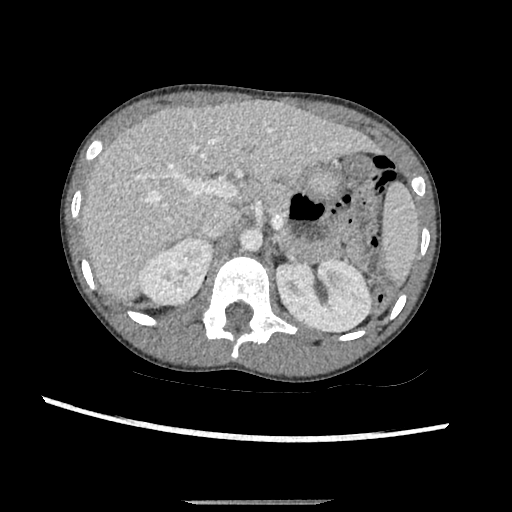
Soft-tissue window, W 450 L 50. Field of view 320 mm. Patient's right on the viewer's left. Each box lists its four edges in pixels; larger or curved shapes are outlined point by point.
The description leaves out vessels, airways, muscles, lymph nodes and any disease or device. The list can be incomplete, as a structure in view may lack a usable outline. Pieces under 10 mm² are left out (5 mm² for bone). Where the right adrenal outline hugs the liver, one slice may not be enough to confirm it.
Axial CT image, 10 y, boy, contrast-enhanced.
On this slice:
Liver: outline (253, 99) (283, 102) (354, 128) (371, 139) (381, 153) (353, 151) (267, 181) (223, 236) (211, 240) (185, 235) (156, 249) (141, 266) (137, 281) (139, 295) (125, 301) (115, 300) (98, 280) (82, 231) (84, 188) (98, 157) (125, 130) (164, 108)
Right kidney: outline (188, 237) (201, 238) (211, 245) (213, 254) (207, 272) (199, 288) (189, 299) (176, 305) (160, 304) (147, 296) (140, 287) (144, 265) (154, 253)
Spinal canal: outline (237, 301) (246, 302) (250, 306) (252, 312) (249, 322) (242, 326) (233, 325) (226, 316) (226, 308) (231, 303)
Pancreas: outline (274, 181) (286, 186) (289, 189) (285, 198) (281, 214) (267, 206) (264, 203) (261, 196) (261, 189) (263, 186)
Left kidney: outline (332, 259) (342, 260) (361, 273) (371, 302) (368, 314) (360, 323) (337, 333) (314, 329) (296, 320) (283, 304) (275, 280) (275, 270) (284, 262) (308, 265) (314, 275) (313, 288) (320, 304) (324, 305) (328, 301) (328, 293) (316, 274) (321, 262)
Small intestine: outline (345, 184) (357, 189) (362, 233) (359, 262) (362, 270) (338, 257) (311, 264) (302, 261) (288, 250) (281, 237) (283, 212) (289, 192) (301, 187) (312, 196) (331, 202) (341, 195)
Stomach: outline (315, 166) (328, 166) (337, 170) (340, 173) (342, 177) (341, 192) (335, 199) (322, 199) (309, 192) (298, 181) (296, 181) (295, 177) (298, 174) (308, 168)
Large intestine: outline (358, 152) (388, 155) (395, 161) (399, 171) (399, 177) (385, 190) (379, 234) (379, 254) (385, 273) (395, 287) (396, 295) (378, 316) (370, 313) (373, 299) (361, 264) (364, 236) (358, 187) (348, 180) (340, 166) (343, 155)
Spleen: outline (396, 181) (402, 183) (409, 192) (418, 218) (415, 256) (409, 272) (398, 285) (387, 272) (381, 250) (386, 193)
Skeleton: left=71, top=191, right=81, bottom=217; left=81, top=260, right=94, bottom=289; left=86, top=141, right=102, bottom=159; outline (129, 311) (147, 315) (152, 318) (155, 321) (155, 323) (153, 325) (140, 324) (129, 316); outline (235, 257) (253, 259) (265, 269) (271, 310) (277, 317) (294, 326) (296, 331) (294, 333) (275, 331) (264, 343) (244, 341) (237, 348) (237, 356) (233, 357) (232, 352) (237, 340) (253, 330) (249, 325) (253, 308) (242, 299) (226, 306) (224, 310) (226, 321) (222, 329) (229, 332) (232, 339) (208, 338) (203, 318) (210, 306) (214, 281) (219, 269); left=339, top=330, right=364, bottom=340; left=390, top=295, right=406, bottom=319; left=411, top=176, right=425, bottom=195; left=420, top=228, right=430, bottom=254
Outer skin contour: outline (180, 84) (221, 84) (277, 92) (308, 92) (349, 100) (389, 122) (423, 160) (435, 185) (441, 221) (435, 270) (419, 307) (407, 324) (363, 362) (334, 377) (301, 383) (268, 379) (232, 369) (167, 369) (145, 360) (124, 345) (82, 297) (70, 273) (60, 230) (62, 193) (76, 152) (91, 130) (123, 103) (144, 92)